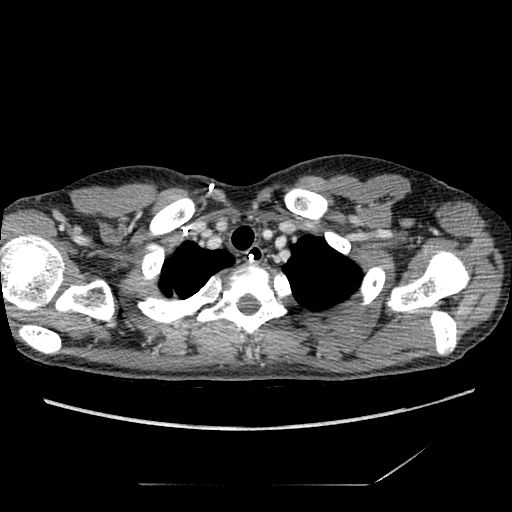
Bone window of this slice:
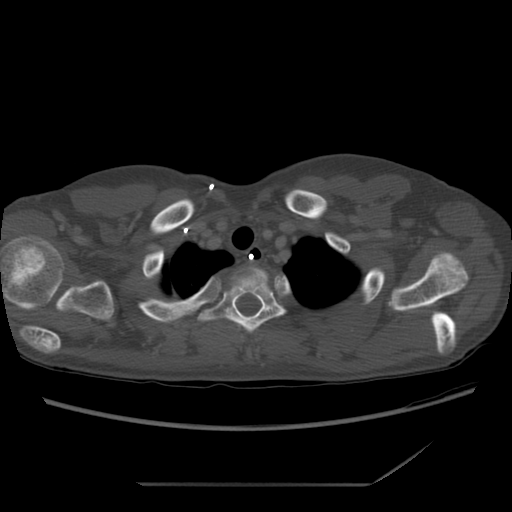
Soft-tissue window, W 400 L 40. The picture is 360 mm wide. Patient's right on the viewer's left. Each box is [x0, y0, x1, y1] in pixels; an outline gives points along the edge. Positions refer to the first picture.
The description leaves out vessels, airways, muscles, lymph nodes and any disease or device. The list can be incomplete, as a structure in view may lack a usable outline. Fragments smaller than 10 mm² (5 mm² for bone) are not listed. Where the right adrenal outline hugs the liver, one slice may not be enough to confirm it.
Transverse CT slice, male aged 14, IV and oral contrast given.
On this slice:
| Organ or tissue | Where |
|---|---|
| Right lung | outline 185,242 192,242 202,250 224,250 233,257 233,262 210,275 194,293 181,297 173,286 169,294 165,293 160,283 162,281 164,264 166,261 170,261 174,253; about 12.0 cm² on this slice |
| Esophagus | [237, 245, 263, 265]; about 1.9 cm² on this slice |
| Spinal canal | [238, 295, 259, 312] |
| Left lung | outline 305,236 324,240 332,250 356,266 361,275 354,291 344,299 318,309 311,309 299,302 292,292 288,276 282,269 292,257 292,247; about 19.0 cm² on this slice |
| Skeleton | outline 21,236 34,236 47,241 57,250 63,263 62,280 54,294 47,302 32,309 19,307 8,300 3,291 5,278 2,268 10,266 2,260 9,249 4,247; [20, 325, 60, 352]; [56, 280, 113, 320]; outline 250,266 265,271 268,276 267,285 276,301 281,302 286,311 282,315 266,320 251,332 241,326 239,328 233,321 224,317 206,321 197,318 202,311 215,306 219,299 211,303 206,302 190,314 170,322 152,319 138,306 148,298 164,301 185,300 197,293 212,277 221,282 218,295 221,299 223,293 232,286 231,278 234,275 245,274 with a hole 247,292 254,295 261,303 261,307 249,316 241,313 235,303; [142, 249, 164, 279]; [150, 198, 194, 234]; [274, 275, 290, 296]; [285, 189, 327, 219]; [325, 232, 350, 253]; [362, 267, 385, 303]; outline 440,252 449,252 460,261 468,276 465,285 457,292 441,297 429,306 405,311 393,309 388,304 392,291 395,288 406,286 419,279 425,273 430,260; [430, 311, 456, 353] |
| Outer skin contour | outline 338,154 379,158 423,172 474,197 510,227 510,294 503,313 492,331 454,363 424,373 343,383 313,379 164,381 108,377 40,365 27,359 18,348 1,296 0,282 1,216 15,201 63,188 97,172 125,166 157,166 244,186 288,166 |